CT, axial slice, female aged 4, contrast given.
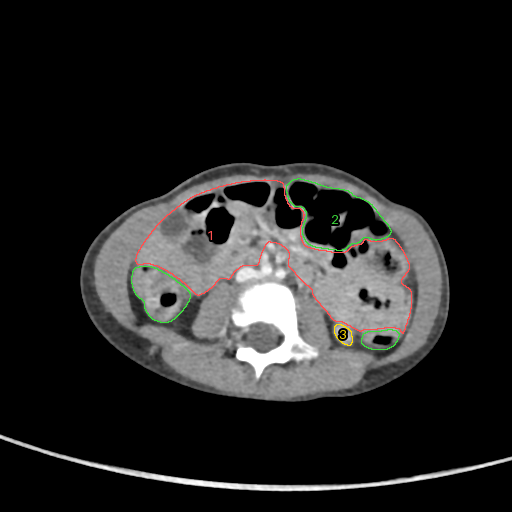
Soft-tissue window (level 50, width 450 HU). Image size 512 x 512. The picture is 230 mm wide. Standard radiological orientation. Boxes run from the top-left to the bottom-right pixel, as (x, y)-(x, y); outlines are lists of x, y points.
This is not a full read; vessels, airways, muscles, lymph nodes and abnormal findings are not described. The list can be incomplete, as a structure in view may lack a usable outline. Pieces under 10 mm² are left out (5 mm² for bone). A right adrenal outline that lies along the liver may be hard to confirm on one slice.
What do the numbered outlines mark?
1: small intestine
2: large intestine
3: left kidney
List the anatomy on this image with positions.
Small intestine: outline (264, 179) (282, 182) (289, 205) (303, 211) (300, 235) (308, 247) (344, 252) (364, 239) (395, 239) (409, 263) (409, 269) (401, 280) (411, 291) (411, 308) (403, 333) (394, 327) (359, 331) (333, 320) (315, 299) (312, 290) (288, 266) (288, 251) (275, 242) (269, 241) (265, 245) (257, 265) (241, 266) (229, 279) (220, 278) (199, 295) (166, 270) (149, 263) (136, 263) (138, 250) (155, 226) (190, 197) (226, 184); 40.3 cm²
Large intestine: (131, 266)-(190, 322); outline (297, 178) (348, 190) (368, 201) (388, 224) (390, 234) (376, 240) (364, 237) (342, 250) (308, 244) (302, 234) (306, 212) (302, 207) (294, 206) (286, 192) (286, 185); (361, 329)-(399, 349); 15.5 cm²
Left kidney: (334, 324)-(352, 345)
Bones: outline (271, 284) (285, 286) (291, 292) (295, 303) (297, 334) (317, 354) (308, 358) (291, 358) (284, 362) (270, 363) (256, 377) (254, 367) (249, 362) (236, 357) (238, 348) (250, 347) (264, 354) (280, 346) (285, 336) (275, 325) (264, 321) (255, 321) (246, 326) (237, 325) (232, 315) (234, 310) (243, 311) (239, 299) (245, 291) (251, 291) (256, 286)
Skin surface: outline (299, 163) (328, 166) (357, 178) (416, 212) (432, 230) (447, 269) (449, 299) (441, 334) (420, 362) (396, 379) (356, 395) (299, 402) (262, 401) (216, 395) (171, 381) (130, 359) (102, 335) (84, 304) (81, 270) (88, 249) (108, 224) (137, 204) (215, 167)